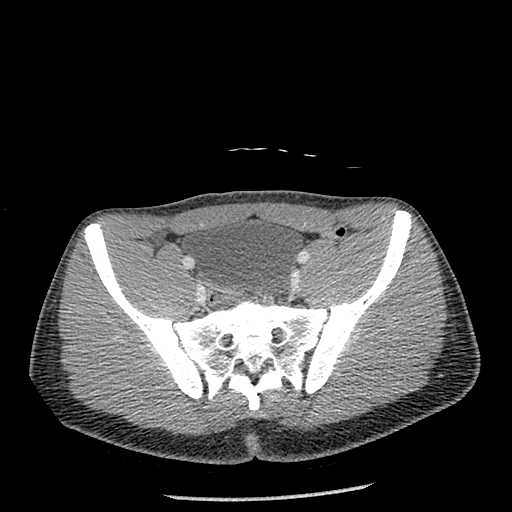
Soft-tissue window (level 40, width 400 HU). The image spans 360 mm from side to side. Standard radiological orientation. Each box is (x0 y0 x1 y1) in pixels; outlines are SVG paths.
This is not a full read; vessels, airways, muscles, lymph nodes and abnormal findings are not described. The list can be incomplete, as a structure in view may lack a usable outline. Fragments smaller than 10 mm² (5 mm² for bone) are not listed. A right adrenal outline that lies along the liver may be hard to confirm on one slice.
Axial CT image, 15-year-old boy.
On this slice:
| Structure | Location |
|---|---|
| Urinary bladder | outline M247 220L282 226L302 237L290 281L282 291L245 293L219 287L201 275L193 257L182 249V239L189 233Z |
| Large intestine | (205 285 234 306); (321 224 347 239) |
| Bones | outline M400 210L408 213L411 223L397 271L358 318L325 382L312 393L306 390L305 381L315 351L312 347L303 353L301 387L296 388L283 375L280 387L264 389L257 394L259 406L256 409L250 407L243 393L226 385H221L210 397L205 370L197 363L194 365L201 382L200 396L194 398L181 390L145 333L103 284L84 232L91 224L99 226L114 277L128 302L146 316L170 320L175 324L190 322L213 312L232 310L245 302L265 308H321L329 313L331 306L355 301L373 285L380 272L394 217Z with a hole M278 326L286 336L279 343H273L271 330Z with a hole M226 333L233 336V343L221 349L220 337Z with a hole M267 357L274 360L275 369L265 374L255 386L245 376L231 374L232 367L240 361L251 372L257 371Z |
| Skin surface | outline M236 190L385 196L413 207L443 251L473 326L479 350V372L469 391L449 407L380 439L337 455L296 463L254 460L220 466L173 461L110 445L66 425L36 386L30 373V354L42 304L76 228L89 215L108 208L141 209L199 194Z |